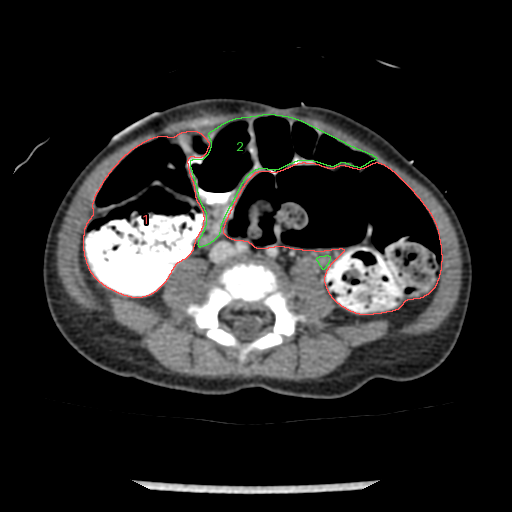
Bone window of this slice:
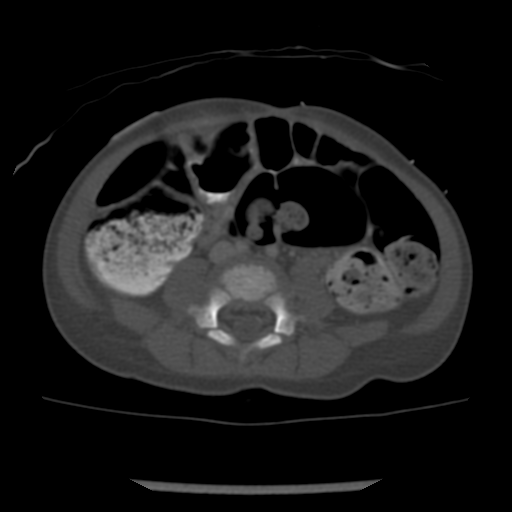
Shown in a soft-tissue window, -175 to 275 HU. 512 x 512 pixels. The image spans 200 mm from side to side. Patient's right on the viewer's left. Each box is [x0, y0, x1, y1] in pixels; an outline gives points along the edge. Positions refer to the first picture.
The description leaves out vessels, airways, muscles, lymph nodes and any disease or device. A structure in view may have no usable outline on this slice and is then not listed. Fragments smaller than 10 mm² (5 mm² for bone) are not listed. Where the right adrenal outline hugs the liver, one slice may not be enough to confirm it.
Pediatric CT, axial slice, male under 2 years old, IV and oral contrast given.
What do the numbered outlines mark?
1: large bowel
2: small bowel
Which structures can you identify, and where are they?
- Small bowel: outline 262,114 301,120 377,158 361,167 344,162 330,166 312,160 298,160 275,170 256,169 241,184 223,219 219,235 199,247 197,244 206,224 206,213 198,197 190,160 202,159 208,153 210,131 235,118; [316, 255, 330, 269]; area 14.2 cm²
- Large bowel: outline 186,131 197,131 209,142 203,156 191,156 187,161 195,196 203,211 201,231 191,253 175,265 156,291 142,297 118,293 93,276 84,256 84,228 93,214 94,196 111,169 131,149 153,137 173,137; outline 302,162 328,168 345,165 358,169 378,162 394,171 420,198 436,223 442,261 435,287 423,297 408,299 392,311 355,313 337,303 324,282 326,270 343,249 256,248 247,241 234,240 223,233 238,194 255,172 276,172; area 55.4 cm²
- Bone: outline 241,264 262,266 270,271 274,276 276,287 273,291 266,293 257,300 249,301 240,297 233,298 218,310 218,328 230,334 235,340 234,345 224,345 209,337 207,335 209,329 200,328 196,323 195,316 188,309 191,306 200,308 206,304 213,289 224,290 225,284 221,281 222,275 225,271; outline 278,292 284,298 287,310 297,318 294,322 293,332 290,335 281,334 280,335 282,340 280,343 276,345 263,349 253,347 244,353 243,351 255,341 268,333 273,332 273,328 276,322 276,315 271,308 264,302 268,297
- Body surface (skin): outline 205,99 239,100 274,113 315,108 341,114 382,138 439,191 463,232 470,258 471,282 459,335 450,352 436,367 419,377 377,381 328,399 300,398 263,390 201,394 161,387 110,372 85,358 67,341 50,312 43,276 48,233 64,196 86,166 123,130 162,110